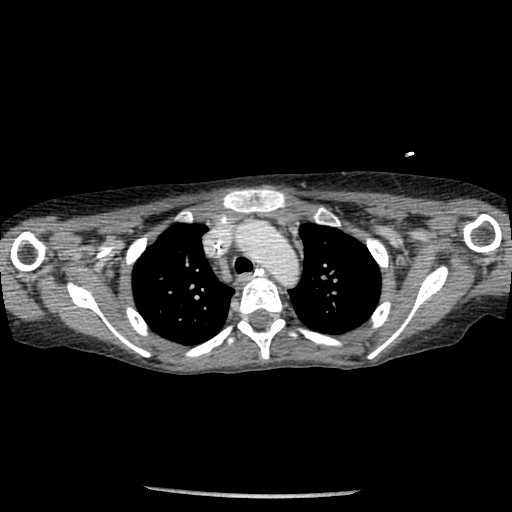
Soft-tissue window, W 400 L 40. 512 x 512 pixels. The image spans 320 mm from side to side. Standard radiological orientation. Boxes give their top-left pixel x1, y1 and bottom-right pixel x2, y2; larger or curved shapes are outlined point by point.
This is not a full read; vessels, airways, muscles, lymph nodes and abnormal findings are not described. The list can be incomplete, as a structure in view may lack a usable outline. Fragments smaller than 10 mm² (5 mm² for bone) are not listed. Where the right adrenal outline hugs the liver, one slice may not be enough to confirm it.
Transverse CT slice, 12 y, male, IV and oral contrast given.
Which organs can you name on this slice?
Spinal canal, right lung, left lung and esophagus.
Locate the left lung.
Outline [304, 224, 333, 228, 355, 239, 367, 249, 379, 270, 379, 297, 373, 310, 363, 322, 341, 333, 325, 333, 310, 328, 299, 318, 290, 298, 290, 291, 299, 284, 304, 271, 304, 243, 300, 236, 300, 227] with a hole [332, 269, 335, 271, 327, 280, 319, 277].
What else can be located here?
Spinal canal: x1=250 y1=308 x2=271 y2=327
Right lung: outline [176, 224, 201, 224, 205, 227, 201, 236, 204, 257, 216, 278, 233, 291, 220, 329, 204, 341, 193, 344, 180, 343, 154, 331, 139, 311, 132, 288, 132, 272, 138, 259, 161, 234]
Esophagus: x1=252 y1=264 x2=268 y2=278
Bones: x1=11 y1=232 x2=45 y2=270; outline [69, 284, 72, 284, 88, 291, 94, 299, 98, 309, 108, 323, 127, 341, 134, 346, 146, 351, 149, 355, 144, 356, 124, 343, 108, 327, 102, 318, 92, 309, 77, 305, 69, 294, 67, 287]; outline [142, 238, 145, 238, 146, 240, 144, 249, 132, 262, 128, 263, 126, 261, 128, 250, 136, 241]; outline [128, 308, 134, 310, 142, 318, 146, 325, 145, 335, 139, 333, 131, 324, 127, 316]; x1=176 y1=211 x2=191 y2=221; outline [229, 327, 229, 333, 219, 344, 214, 346, 208, 352, 196, 356, 187, 355, 187, 353, 190, 350, 211, 340]; x1=224 y1=190 x2=283 y2=211; x1=228 y1=338 x2=232 y2=342; outline [277, 319, 282, 319, 284, 321, 284, 324, 272, 336, 269, 342, 268, 356, 267, 358, 264, 358, 262, 357, 261, 349, 258, 344, 247, 334, 245, 334, 238, 327, 238, 324, 243, 320, 251, 327, 253, 332, 266, 333, 271, 329, 271, 325]; x1=240 y1=278 x2=281 y2=313; x1=290 y1=332 x2=296 y2=338; outline [302, 330, 331, 338, 337, 341, 338, 343, 334, 345, 317, 343, 306, 337]; x1=315 y1=208 x2=339 y2=226; outline [369, 239, 378, 242, 384, 248, 387, 254, 386, 267, 378, 263, 369, 250, 367, 246, 367, 241]; outline [441, 267, 444, 267, 447, 270, 445, 280, 441, 287, 426, 298, 417, 307, 401, 331, 386, 346, 373, 357, 368, 357, 371, 353, 386, 342, 402, 326, 413, 309, 422, 283, 430, 274]; x1=372 y1=302 x2=389 y2=327; x1=463 y1=214 x2=501 y2=252
Skin surface: outline [360, 170, 449, 178, 496, 194, 510, 214, 511, 282, 510, 297, 504, 309, 497, 315, 480, 319, 449, 345, 370, 367, 351, 369, 281, 367, 239, 373, 181, 375, 146, 369, 76, 349, 31, 346, 21, 342, 12, 331, 1, 298, 1, 224, 30, 206, 61, 196, 139, 185, 201, 182, 259, 174]